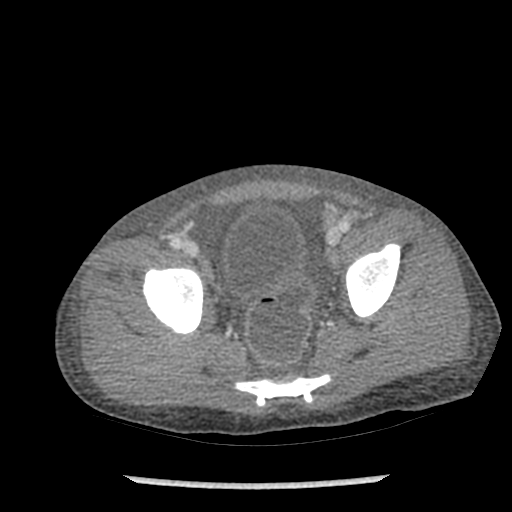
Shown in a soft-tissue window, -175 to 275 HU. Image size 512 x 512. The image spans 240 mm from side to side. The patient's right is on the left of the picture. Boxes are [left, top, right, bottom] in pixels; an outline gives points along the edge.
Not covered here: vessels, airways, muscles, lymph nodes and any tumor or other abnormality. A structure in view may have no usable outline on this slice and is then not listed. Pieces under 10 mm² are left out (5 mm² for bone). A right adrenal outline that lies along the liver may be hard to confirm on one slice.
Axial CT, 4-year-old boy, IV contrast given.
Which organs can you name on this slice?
Urinary bladder and rectum.
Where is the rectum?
Outline 305,281 312,281 318,291 318,296 310,308 313,326 307,345 296,359 286,364 273,364 260,359 250,348 246,336 250,308 262,300 282,297.
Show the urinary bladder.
Outline 255,206 282,208 297,221 305,237 304,264 285,289 258,299 242,299 234,293 228,280 224,250 238,217.
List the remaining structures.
Bones: outline 168,268 192,270 201,281 202,314 200,321 193,331 185,334 174,331 162,322 151,310 143,292 145,275 149,270; outline 325,374 329,376 329,381 310,391 309,393 312,398 310,402 306,401 304,396 300,394 296,396 284,395 270,398 265,397 264,404 258,405 256,402 257,396 255,394 248,391 243,391 236,387 236,383 238,382 268,380 273,383 288,383 298,378 316,378; outline 388,244 399,246 399,263 392,290 388,298 376,311 368,316 359,316 354,311 349,300 346,286 347,271 359,258 369,253 378,252
Skin surface: outline 253,164 303,165 355,176 417,202 449,228 487,289 499,322 491,354 467,394 435,407 387,413 337,427 224,436 173,433 123,423 93,409 74,393 56,358 55,315 64,291 97,242 120,218 145,202 203,176